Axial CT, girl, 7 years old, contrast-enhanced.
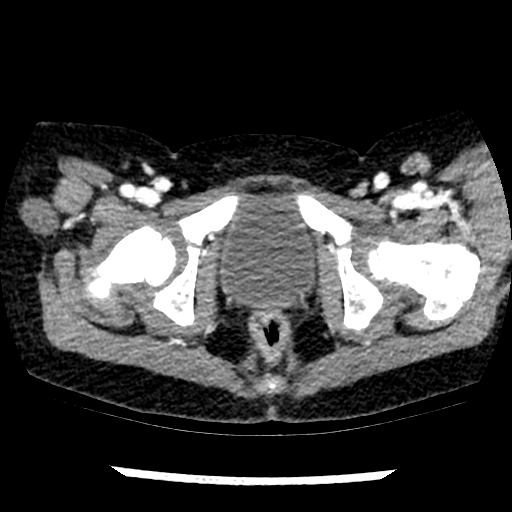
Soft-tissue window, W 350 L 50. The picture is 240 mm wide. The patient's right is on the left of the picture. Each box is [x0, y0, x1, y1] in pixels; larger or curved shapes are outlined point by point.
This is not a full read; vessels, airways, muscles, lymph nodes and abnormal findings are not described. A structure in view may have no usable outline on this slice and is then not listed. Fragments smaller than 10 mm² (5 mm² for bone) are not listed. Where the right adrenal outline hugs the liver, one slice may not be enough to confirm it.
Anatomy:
Right femoral head at outline 146,224 164,235 175,249 175,263 167,279 157,287 143,282 114,284 104,298 92,297 87,287 94,278 97,267 118,241. The urinary bladder is at outline 268,199 295,205 307,231 314,280 309,288 291,299 252,304 239,299 220,283 221,256 226,233 237,212 248,202. Rectum: [248, 310, 290, 363]. The left proximal femur is at outline 385,241 405,246 435,243 463,245 478,261 477,275 469,297 461,302 453,315 430,319 425,312 425,293 417,291 405,280 380,279 372,274 369,253. Other bones: outline 227,196 236,198 235,208 227,223 220,229 207,233 197,246 199,255 193,290 193,321 187,325 180,325 154,305 156,294 183,271 188,260 187,250 193,244 184,236 180,222; outline 301,196 313,198 350,226 349,238 344,244 350,250 350,261 354,269 369,281 382,297 378,310 360,329 348,327 344,323 344,294 337,256 340,246 329,232 314,229 306,222 298,203. Skin surface at outline 449,112 465,115 476,128 510,207 510,302 485,366 468,385 358,419 230,425 149,415 116,407 47,383 26,365 1,302 1,209 24,149 42,124 74,121 123,126 172,146 238,134 290,134 363,148 394,130.